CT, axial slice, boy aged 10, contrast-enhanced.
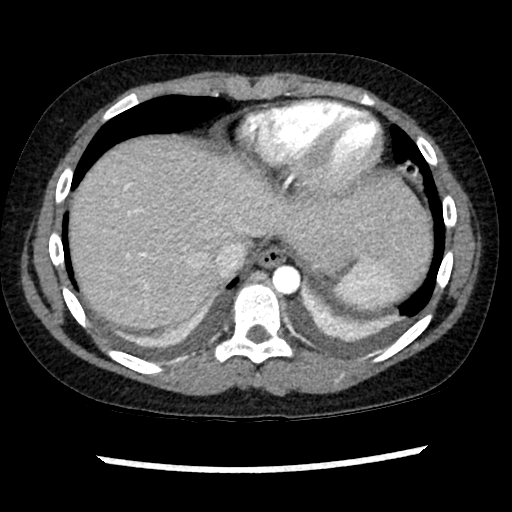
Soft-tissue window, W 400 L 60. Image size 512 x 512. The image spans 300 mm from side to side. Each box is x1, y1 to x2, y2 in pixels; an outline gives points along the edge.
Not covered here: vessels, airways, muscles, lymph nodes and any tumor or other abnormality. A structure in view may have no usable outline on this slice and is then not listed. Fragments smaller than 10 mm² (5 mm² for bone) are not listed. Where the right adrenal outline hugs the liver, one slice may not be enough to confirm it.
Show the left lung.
Outline [393, 126, 396, 126, 405, 133, 422, 156, 430, 172, 430, 177, 435, 189, 435, 197, 441, 205, 441, 218, 443, 221, 443, 250, 431, 294, 427, 302, 413, 314, 405, 311, 403, 306, 412, 299, 428, 278, 436, 249, 436, 232, 434, 230, 434, 216, 430, 206, 430, 198, 426, 192, 426, 179, 424, 174, 420, 170, 420, 166, 410, 157, 406, 157, 402, 161, 396, 159, 391, 131].
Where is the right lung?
At x1=64 y1=228 x2=66 y2=244; outline [162, 96, 208, 96, 219, 98, 226, 105, 218, 113, 190, 127, 168, 132, 141, 133, 115, 143, 92, 163, 74, 186, 72, 181, 78, 163, 97, 132, 115, 116].
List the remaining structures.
Liver: outline [164, 134, 203, 138, 258, 165, 282, 192, 312, 201, 341, 196, 382, 169, 392, 172, 410, 188, 428, 217, 431, 249, 421, 281, 404, 296, 404, 283, 398, 273, 385, 261, 366, 251, 343, 267, 323, 274, 313, 269, 281, 237, 267, 235, 252, 244, 241, 268, 207, 303, 178, 325, 161, 331, 142, 332, 125, 329, 103, 319, 84, 299, 72, 265, 68, 235, 71, 201, 86, 173, 108, 150, 132, 138]
Heart: outline [318, 97, 368, 108, 379, 120, 384, 133, 379, 161, 358, 184, 339, 195, 311, 199, 286, 191, 274, 182, 263, 165, 220, 145, 209, 135, 209, 128, 215, 120, 240, 108]
Vertebral canal: outline [256, 323, 262, 324, 267, 330, 267, 337, 259, 343, 250, 341, 246, 336, 247, 329, 251, 325]
Esophagus: outline [269, 245, 276, 245, 280, 247, 285, 252, 286, 256, 284, 262, 274, 268, 265, 268, 259, 265, 256, 261, 256, 256, 258, 252]
Spleen: outline [362, 254, 372, 256, 386, 264, 396, 274, 402, 285, 401, 296, 392, 305, 372, 313, 354, 311, 341, 305, 334, 298, 331, 291]
Bone: outline [53, 234, 57, 235, 59, 238, 63, 251, 63, 260, 56, 265, 52, 261, 49, 254, 49, 239]; outline [66, 169, 69, 169, 71, 171, 71, 182, 69, 185, 69, 190, 60, 201, 57, 201, 56, 186, 60, 176]; outline [64, 288, 71, 292, 79, 302, 84, 313, 85, 325, 82, 325, 70, 311, 63, 296]; outline [131, 94, 135, 95, 137, 103, 120, 111, 111, 117, 106, 119, 104, 118, 104, 115, 108, 110]; outline [111, 351, 123, 352, 146, 362, 152, 363, 156, 365, 160, 369, 160, 371, 154, 373, 142, 373, 136, 371, 116, 361, 110, 355, 109, 353]; outline [256, 284, 268, 287, 275, 295, 279, 313, 279, 327, 276, 335, 288, 345, 291, 354, 271, 355, 260, 362, 255, 362, 243, 354, 234, 354, 220, 361, 216, 357, 216, 348, 230, 340, 234, 335, 236, 300, 245, 287] with a hole [256, 323, 263, 325, 273, 336, 268, 341, 255, 344, 245, 337, 247, 330]; x1=362 y1=95 x2=373 y2=104; outline [428, 315, 430, 316, 430, 319, 427, 325, 414, 339, 392, 355, 378, 361, 374, 360, 392, 346, 412, 326]; outline [421, 137, 432, 147, 435, 153, 437, 161, 434, 164, 430, 163, 424, 157, 418, 146, 417, 142, 418, 139]; outline [449, 252, 452, 255, 452, 266, 449, 278, 445, 285, 442, 287, 437, 280, 437, 276, 442, 261]; outline [448, 196, 453, 200, 456, 209, 456, 220, 453, 225, 447, 225, 444, 221, 443, 201]
Body surface (skin): outline [294, 52, 350, 54, 392, 66, 440, 96, 471, 136, 495, 199, 499, 253, 489, 308, 464, 361, 447, 380, 415, 399, 368, 411, 314, 419, 264, 417, 226, 421, 205, 417, 165, 417, 101, 403, 63, 384, 28, 349, 1, 297, 1, 214, 22, 153, 46, 110, 81, 78, 109, 64, 137, 56]